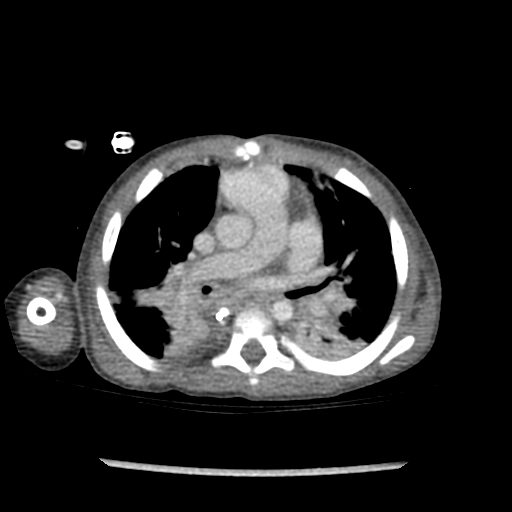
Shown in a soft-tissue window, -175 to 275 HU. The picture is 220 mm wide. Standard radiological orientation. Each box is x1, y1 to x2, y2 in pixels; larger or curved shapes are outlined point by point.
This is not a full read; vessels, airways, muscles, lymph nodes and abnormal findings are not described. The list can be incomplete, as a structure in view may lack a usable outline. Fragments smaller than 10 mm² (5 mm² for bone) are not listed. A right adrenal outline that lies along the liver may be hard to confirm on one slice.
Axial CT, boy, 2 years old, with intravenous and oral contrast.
Anatomy:
- Spinal canal: x1=242 y1=340 x2=264 y2=362
- Right lung: outline [192, 166, 205, 166, 217, 171, 213, 212, 209, 220, 193, 235, 184, 256, 175, 261, 169, 260, 165, 273, 154, 285, 134, 287, 126, 294, 112, 289, 112, 258, 128, 217, 165, 180]; outline [123, 302, 131, 303, 134, 308, 147, 308, 155, 310, 158, 317, 165, 323, 164, 330, 167, 335, 161, 343, 161, 354, 159, 356, 146, 352, 129, 335, 120, 322, 117, 306]
- Left lung: x1=294 y1=169 x2=309 y2=178; outline [333, 181, 366, 198, 381, 215, 389, 234, 395, 292, 387, 318, 370, 341, 359, 335, 351, 337, 344, 331, 345, 319, 351, 318, 358, 307, 358, 299, 349, 293, 354, 278, 347, 271, 358, 250, 351, 250, 342, 261, 337, 258, 329, 262, 326, 259, 324, 224, 315, 192, 332, 191]
- Esophagus: x1=215 y1=305 x2=231 y2=322
- Skeleton: x1=27 y1=297 x2=55 y2=325; outline [98, 287, 102, 288, 105, 292, 115, 318, 124, 333, 146, 356, 153, 361, 154, 369, 147, 369, 136, 364, 128, 358, 118, 347, 110, 335, 102, 318, 97, 301]; outline [116, 212, 120, 215, 120, 226, 111, 255, 106, 261, 104, 261, 102, 257, 103, 238, 109, 221]; x1=136 y1=169 x2=161 y2=200; outline [249, 312, 259, 312, 269, 322, 262, 334, 271, 335, 273, 337, 276, 342, 277, 350, 293, 362, 292, 369, 286, 370, 274, 366, 261, 373, 254, 372, 253, 370, 266, 355, 263, 346, 255, 337, 249, 338, 243, 344, 239, 352, 250, 368, 251, 370, 249, 372, 243, 372, 228, 364, 215, 366, 212, 363, 215, 358, 227, 351, 233, 334, 242, 331, 242, 329, 236, 325, 238, 317, 243, 313]; x1=236 y1=142 x2=259 y2=155; x1=250 y1=377 x2=257 y2=384; outline [396, 318, 396, 327, 393, 334, 381, 352, 367, 365, 356, 372, 347, 375, 334, 375, 308, 369, 282, 342, 283, 336, 312, 357, 328, 361, 337, 361, 350, 357, 370, 345]; x1=335 y1=168 x2=369 y2=195; x1=380 y1=336 x2=414 y2=364; x1=390 y1=219 x2=407 y2=284
- Outer skin contour: outline [208, 134, 235, 137, 285, 134, 336, 144, 364, 158, 399, 191, 427, 239, 441, 286, 435, 338, 414, 365, 390, 379, 332, 397, 313, 400, 229, 397, 214, 400, 199, 399, 176, 390, 139, 393, 116, 387, 98, 375, 82, 351, 66, 367, 44, 369, 20, 350, 6, 311, 12, 289, 25, 276, 46, 268, 59, 268, 73, 278, 94, 213, 118, 175, 159, 146]